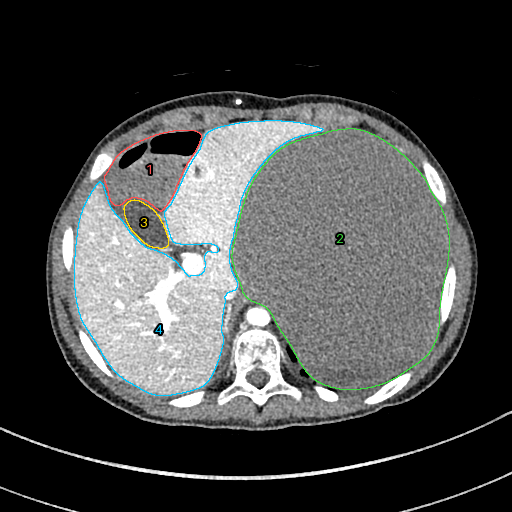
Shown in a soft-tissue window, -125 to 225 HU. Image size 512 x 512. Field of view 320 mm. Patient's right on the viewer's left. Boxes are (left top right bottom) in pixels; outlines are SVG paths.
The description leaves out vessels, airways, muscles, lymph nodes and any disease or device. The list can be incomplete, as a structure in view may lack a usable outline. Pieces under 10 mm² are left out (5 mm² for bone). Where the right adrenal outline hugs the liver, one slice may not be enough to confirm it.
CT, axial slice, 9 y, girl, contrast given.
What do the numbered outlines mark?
1: large intestine
2: stomach
3: gallbladder
4: liver
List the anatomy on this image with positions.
Liver: outline M264 120L300 122L323 129L295 137L277 148L259 167L243 193L229 250V262L237 287L224 297L223 344L211 377L203 386L190 391L171 395L148 393L111 368L80 318L74 289V256L82 208L100 181L111 208L142 244L171 257L189 276L198 275L204 270L205 253L216 252L218 248L210 243L173 242L164 211L208 131L239 122Z
Large intestine: outline M173 130H195L201 134V138L167 205L160 211L136 197L114 205L110 201L104 175L115 157L140 140Z
Gallbladder: outline M134 199L148 205L159 216L168 237V245L166 247L158 248L149 246L131 230L126 221L123 208L128 201Z
Right adrenal gland: (224 302 232 332)
Stomach: outline M346 128L378 136L413 164L441 206L449 234L439 327L431 350L397 377L360 389L330 387L305 371L270 312L242 292L231 257L244 199L267 160L291 142Z
Spinal canal: outline M254 369L263 370L266 373L267 380L264 384L256 386L249 381V374Z
Bones: outline M69 228L71 229L73 234V255L71 264L69 268H67L63 260L62 240L64 238L65 232Z; outline M81 331L89 338L101 356L105 366L111 375H108L100 369L89 356L80 339Z; outline M100 154H106L109 156L111 158V162L97 177L93 179L90 175L96 159Z; outline M199 391L203 392L201 399L198 403L192 406L180 407L170 403L172 400Z; outline M254 329L266 331L275 338L280 350L279 372L282 379L300 393L298 399L287 393H274L262 404H258L249 396L242 394L235 395L222 404L218 402L220 394L230 387L236 378L235 341L244 332Z with a hole M258 366H261L270 374V380L259 390L245 380L246 372Z; (316 386 337 401); outline M404 374H409V378L406 383L395 393L376 403L366 402V400L369 397L376 393L387 383Z; outline M426 163L434 169L442 183L445 193L444 202L435 195L428 183L424 169V164Z; outline M450 268H453L455 274V287L450 310L447 317L443 321L441 315L442 294L446 276Z
Skin surface: outline M223 90L273 97L325 94L369 104L407 126L445 172L473 234L477 282L471 317L459 350L437 379L416 397L350 421L266 433L168 427L142 421L110 405L88 389L67 363L50 321L46 256L52 224L76 176L97 144L131 116L182 96Z